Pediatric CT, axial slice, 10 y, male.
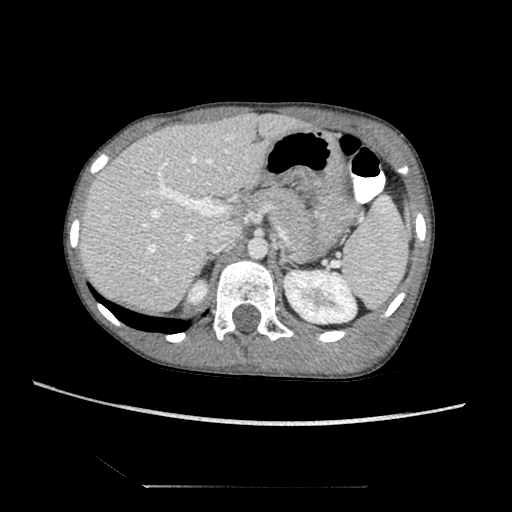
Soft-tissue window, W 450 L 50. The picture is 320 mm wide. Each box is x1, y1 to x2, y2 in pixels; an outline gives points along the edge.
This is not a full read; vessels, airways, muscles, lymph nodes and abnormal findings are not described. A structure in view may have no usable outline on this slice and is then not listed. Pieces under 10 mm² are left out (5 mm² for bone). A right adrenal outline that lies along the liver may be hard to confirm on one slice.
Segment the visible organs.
Liver: outline [247, 113, 277, 113, 313, 125, 291, 129, 273, 138, 265, 150, 258, 181, 247, 189, 227, 194, 193, 195, 165, 184, 156, 189, 158, 197, 194, 213, 206, 217, 230, 217, 210, 230, 206, 257, 171, 310, 164, 312, 126, 305, 101, 294, 85, 274, 78, 252, 84, 199, 95, 178, 120, 153, 156, 130, 174, 125, 216, 122]; x1=405 y1=203 x2=411 y2=239. The right lung is at outline [97, 296, 136, 314, 150, 316, 152, 318, 165, 318, 168, 320, 176, 320, 183, 323, 185, 327, 182, 330, 172, 333, 165, 333, 163, 331, 147, 331, 144, 329, 139, 329, 137, 327, 133, 327, 119, 319, 103, 303, 98, 300]. The right kidney is at x1=186 y1=279 x2=208 y2=305. The vertebral canal is at x1=232 y1=304 x2=261 y2=331. The pancreas is at outline [271, 187, 284, 187, 296, 192, 309, 208, 312, 217, 312, 253, 309, 260, 300, 261, 296, 257, 291, 246, 292, 237, 281, 224, 277, 216, 278, 206, 275, 203, 263, 203, 257, 207, 252, 205, 252, 194, 254, 192]. Stomach at outline [303, 129, 324, 131, 334, 138, 345, 161, 359, 209, 357, 217, 341, 237, 319, 254, 315, 252, 314, 214, 307, 189, 295, 180, 274, 183, 262, 174, 267, 152, 273, 142]. The left adrenal is at x1=278 y1=247 x2=299 y2=267. The left kidney is at outline [291, 270, 323, 270, 338, 273, 345, 280, 353, 295, 356, 305, 355, 315, 347, 321, 328, 324, 313, 323, 304, 319, 292, 308, 284, 290, 284, 276]. Large bowel at outline [345, 133, 358, 136, 381, 158, 383, 163, 385, 185, 366, 203, 358, 202, 352, 175, 338, 140, 338, 136]. Spleen: outline [384, 194, 393, 203, 403, 225, 407, 238, 407, 260, 403, 275, 394, 290, 382, 304, 371, 309, 352, 288, 344, 274, 343, 249, 374, 201]. Bone: x1=70 y1=220 x2=79 y2=246; x1=91 y1=154 x2=107 y2=172; x1=97 y1=304 x2=119 y2=325; x1=166 y1=333 x2=185 y2=342; outline [240, 261, 255, 263, 268, 271, 275, 296, 275, 316, 292, 332, 292, 335, 272, 340, 267, 335, 260, 333, 257, 328, 261, 319, 259, 309, 252, 303, 243, 302, 237, 305, 231, 313, 233, 330, 227, 331, 222, 339, 217, 337, 214, 321, 220, 276, 226, 267]; x1=319 y1=331 x2=344 y2=342; x1=385 y1=293 x2=404 y2=316; x1=398 y1=167 x2=407 y2=173; x1=415 y1=214 x2=425 y2=240. The body surface (skin) is at outline [230, 101, 315, 102, 359, 110, 395, 127, 416, 152, 433, 203, 435, 234, 431, 262, 421, 297, 403, 339, 391, 357, 372, 373, 349, 381, 291, 381, 251, 375, 221, 377, 167, 369, 140, 357, 122, 344, 98, 322, 80, 297, 66, 264, 63, 232, 72, 190, 89, 158, 139, 118, 199, 104].